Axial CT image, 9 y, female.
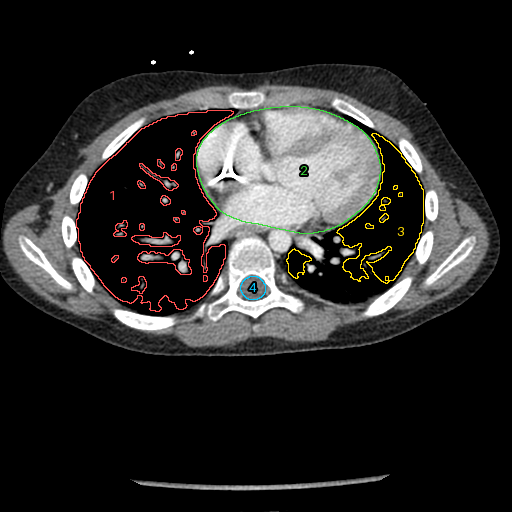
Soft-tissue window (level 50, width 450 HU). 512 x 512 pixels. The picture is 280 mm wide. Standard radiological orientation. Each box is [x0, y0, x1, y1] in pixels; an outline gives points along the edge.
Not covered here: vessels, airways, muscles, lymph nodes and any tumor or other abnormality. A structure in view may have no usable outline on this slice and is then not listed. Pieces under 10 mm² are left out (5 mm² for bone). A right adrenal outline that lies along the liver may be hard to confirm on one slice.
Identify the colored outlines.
1: right lung
2: heart
3: left lung
4: spinal canal
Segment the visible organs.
- Spinal canal: outline 249,276 257,276 265,284 264,294 257,299 246,298 240,290 240,285 242,281
- Right lung: outline 207,110 233,111 199,140 193,155 199,187 216,212 214,218 199,221 209,227 201,264 205,272 208,249 224,244 225,258 219,273 206,293 195,301 186,299 187,305 183,309 176,308 165,295 158,303 159,311 150,310 148,301 141,303 140,295 131,303 122,301 103,285 80,251 76,219 88,184 95,172 141,128 167,116 with a hole 140,163 152,173 167,177 178,185 167,189 141,168 with a hole 124,220 127,225 121,230 126,234 115,236 115,226 with a hole 164,232 171,237 179,235 180,239 171,246 151,246 131,238 135,235 162,237 with a hole 174,249 181,250 184,258 189,260 189,274 181,274 173,263 146,263 137,258 143,251 168,255 with a hole 140,276 146,282 141,293 131,289 139,284
- Left lung: outline 294,248 302,254 309,256 311,258 311,260 306,261 303,264 304,272 303,274 299,272 297,274 297,278 293,277 288,272 288,264 286,261 288,253; outline 372,133 382,136 401,153 423,189 423,223 419,238 401,270 387,283 374,274 366,261 379,259 391,248 388,246 366,255 360,267 368,278 362,276 358,281 350,277 351,274 342,266 346,259 359,254 361,244 352,247 344,245 343,238 336,232 358,216 378,194 384,165
- Heart: outline 280,106 314,108 339,116 361,129 375,148 380,163 375,192 359,211 335,227 299,233 241,221 220,211 201,184 196,155 209,132 240,114
- Esophagus: [227, 224, 258, 237]
- Skeleton: outline 22,233 26,235 30,239 30,241 42,252 54,270 70,284 70,288 64,287 59,284 47,271 22,253 15,242 16,236; outline 66,216 73,221 76,232 76,238 69,247 64,242 61,230 62,221; outline 80,175 84,175 87,181 80,199 76,203 72,203 70,201 70,191 75,180; outline 75,258 80,259 87,266 93,277 94,283 91,288 91,291 88,291 83,287 74,272 72,262; outline 140,120 142,120 140,125 110,155 104,158 102,156 103,153 111,142 128,127; outline 116,310 128,311 145,316 171,318 173,323 161,329 140,329 132,327 121,321 115,314; outline 244,238 258,239 269,249 273,261 273,280 276,288 283,294 299,301 301,303 300,309 292,311 283,306 274,306 256,317 237,310 227,311 215,320 210,317 208,314 209,306 224,296 230,288 230,254 235,244 with a hole 250,273 261,277 269,286 271,293 267,297 257,301 244,301 236,295 240,281; [214, 278, 223, 292]; outline 233,91 240,91 244,93 260,93 263,95 263,102 260,105 251,108 243,106 234,106 229,99 229,95; outline 336,99 341,100 359,110 371,121 373,126 369,126 351,115 341,111 333,104 333,102; outline 406,278 410,278 411,280 407,290 402,297 390,308 375,315 367,315 365,313 375,300; outline 403,139 412,146 418,155 421,162 420,171 417,171 412,166 400,149 399,143; outline 427,232 431,232 433,237 432,248 427,259 423,263 420,263 416,256 416,250 421,238; outline 429,191 433,191 436,194 438,200 438,211 436,217 433,220 427,217 425,209 426,194; outline 472,236 475,238 476,247 459,263 451,267 447,273 441,275 429,284 426,283 427,279 458,247 464,238
- Outer skin contour: outline 324,63 375,66 400,78 431,112 483,193 497,226 499,252 487,279 460,305 405,333 357,347 249,356 155,355 113,345 65,323 26,301 1,280 1,213 8,197 71,113 95,90 143,72 247,73